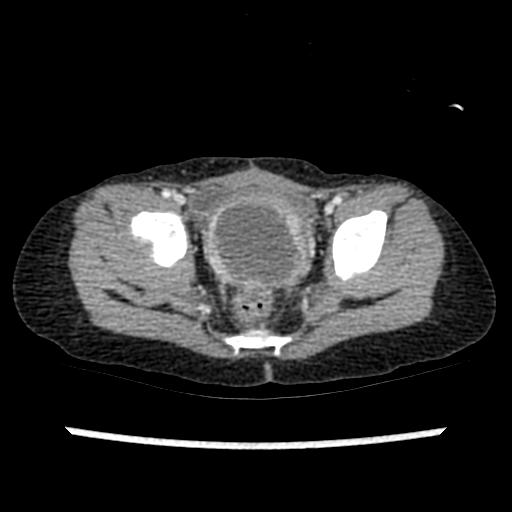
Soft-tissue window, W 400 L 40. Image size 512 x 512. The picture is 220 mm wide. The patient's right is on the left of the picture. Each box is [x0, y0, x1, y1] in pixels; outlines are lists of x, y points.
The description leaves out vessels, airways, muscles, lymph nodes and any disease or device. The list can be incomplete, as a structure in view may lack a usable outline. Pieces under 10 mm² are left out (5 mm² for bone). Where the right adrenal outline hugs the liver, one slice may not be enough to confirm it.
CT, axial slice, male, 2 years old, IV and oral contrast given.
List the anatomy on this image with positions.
Urinary bladder: outline 247,186 267,186 299,198 306,198 312,202 313,210 310,215 303,216 285,200 265,193 240,195 207,213 194,213 189,207 192,198 202,192 216,188 229,189; 3.1 cm²
Rectum: [230, 289, 272, 329]; 2.5 cm²
Prostate: outline 255,195 282,201 305,226 307,265 302,274 286,287 255,289 238,285 221,277 208,256 206,233 213,215 231,202; 14.5 cm²
Bones: [131, 212, 186, 266]; outline 250,329 263,329 266,330 270,336 276,336 281,338 288,337 290,339 279,348 279,352 277,354 275,353 276,347 274,345 264,345 260,347 239,347 236,352 234,347 226,342 227,338 240,336; outline 374,210 381,211 386,215 385,233 379,255 369,269 354,273 344,280 335,272 332,252 335,233 346,220 366,215
Skin surface: outline 212,156 294,158 333,172 392,176 418,187 459,223 487,269 495,298 495,310 488,329 476,342 453,355 383,375 320,384 227,388 84,361 44,339 24,322 13,296 14,269 27,236 46,211 61,200 119,174